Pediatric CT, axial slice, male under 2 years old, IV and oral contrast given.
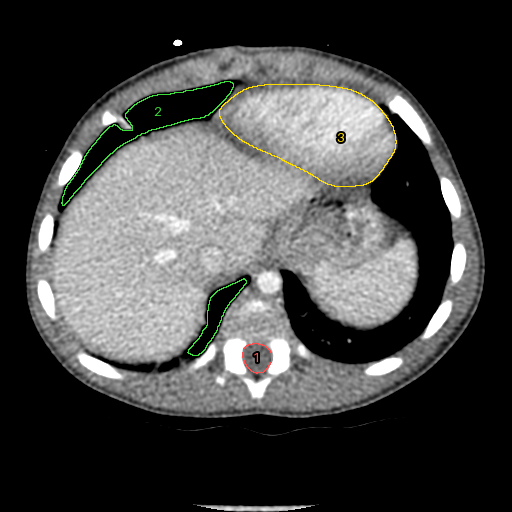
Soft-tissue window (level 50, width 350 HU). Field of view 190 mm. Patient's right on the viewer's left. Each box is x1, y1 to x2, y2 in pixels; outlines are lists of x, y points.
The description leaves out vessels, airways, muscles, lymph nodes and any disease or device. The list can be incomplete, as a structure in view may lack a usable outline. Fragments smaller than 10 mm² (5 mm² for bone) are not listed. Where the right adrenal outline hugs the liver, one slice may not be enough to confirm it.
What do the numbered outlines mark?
1: vertebral canal
2: right lung
3: heart
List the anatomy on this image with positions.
[{"structure": "vertebral canal", "location": ["x1=242 y1=343 x2=271 y2=373"]},
{"structure": "right lung", "location": ["outline [224, 81, 232, 82, 233, 87, 212, 112, 204, 117, 149, 130, 124, 143, 111, 153, 62, 205, 62, 196, 67, 184, 100, 135, 113, 124, 123, 130, 132, 129, 125, 113, 134, 104, 152, 95, 182, 92]", "outline [243, 278, 246, 280, 246, 283, 225, 309, 217, 330, 205, 349, 198, 355, 192, 355, 188, 353, 188, 349, 199, 337, 202, 330, 207, 324, 207, 310, 210, 297, 217, 290]"]},
{"structure": "left lung", "location": ["outline [393, 117, 402, 120, 421, 142, 437, 176, 451, 223, 449, 272, 439, 303, 417, 336, 384, 357, 365, 362, 343, 362, 316, 353, 298, 337, 285, 306, 283, 273, 287, 271, 298, 277, 308, 297, 324, 316, 353, 330, 369, 331, 381, 327, 398, 317, 411, 302, 420, 277, 418, 242, 412, 231, 382, 208, 373, 196, 374, 185, 398, 146]"]},
{"structure": "heart", "location": ["outline [264, 84, 319, 84, 361, 93, 382, 110, 393, 126, 394, 152, 372, 181, 363, 185, 334, 186, 249, 145, 225, 126, 219, 109, 243, 89]"]},
{"structure": "liver", "location": ["outline [188, 131, 212, 132, 243, 153, 308, 180, 313, 188, 271, 219, 258, 252, 247, 264, 217, 277, 209, 285, 196, 326, 178, 351, 151, 360, 109, 356, 83, 343, 69, 328, 59, 309, 53, 270, 60, 232, 77, 199, 118, 154, 145, 141]"]},
{"structure": "spleen", "location": ["outline [405, 236, 410, 236, 414, 241, 418, 273, 414, 291, 397, 315, 377, 326, 358, 327, 340, 322, 324, 312, 313, 289, 314, 273, 318, 266, 341, 270, 356, 267]"]},
{"structure": "stomach", "location": ["outline [319, 189, 362, 190, 382, 215, 385, 228, 383, 246, 359, 263, 345, 267, 320, 263, 294, 264, 275, 256, 271, 252, 271, 242, 280, 221, 295, 203]"]},
{"structure": "bone", "location": ["x1=38 y1=215 x2=53 y2=249", "x1=38 y1=280 x2=54 y2=316", "x1=59 y1=152 x2=81 y2=184", "x1=79 y1=355 x2=117 y2=377", "x1=224 y1=338 x2=245 y2=375", "x1=247 y1=379 x2=268 y2=397", "x1=268 y1=339 x2=289 y2=375", "x1=367 y1=358 x2=400 y2=375", "x1=389 y1=96 x2=428 y2=140", "x1=425 y1=302 x2=451 y2=336", "x1=441 y1=178 x2=460 y2=216", "x1=451 y1=244 x2=465 y2=281"]},
{"structure": "body surface (skin)", "location": ["outline [230, 45, 315, 48, 358, 60, 388, 74, 415, 98, 431, 120, 471, 204, 481, 236, 484, 275, 479, 301, 469, 323, 450, 349, 427, 371, 401, 389, 365, 407, 300, 419, 261, 416, 196, 419, 150, 413, 103, 395, 74, 377, 48, 349, 30, 314, 25, 285, 30, 230, 46, 181, 77, 123, 101, 96, 138, 72, 186, 52]"]}]